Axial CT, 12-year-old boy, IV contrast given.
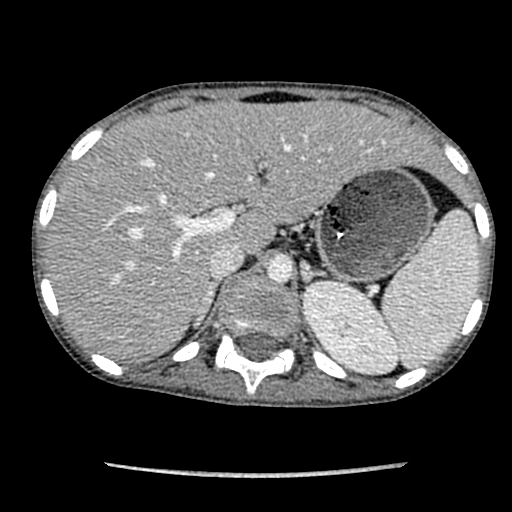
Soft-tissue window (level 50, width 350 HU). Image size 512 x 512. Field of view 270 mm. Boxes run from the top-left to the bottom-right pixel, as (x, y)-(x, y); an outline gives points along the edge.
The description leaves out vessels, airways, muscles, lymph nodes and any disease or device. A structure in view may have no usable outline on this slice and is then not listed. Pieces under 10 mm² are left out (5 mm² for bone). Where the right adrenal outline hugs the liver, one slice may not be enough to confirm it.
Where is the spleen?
Outline (453, 209) (466, 211) (473, 222) (479, 262) (476, 292) (458, 331) (445, 349) (430, 362) (407, 368) (400, 362) (398, 343) (384, 319) (382, 296) (397, 272) (422, 247) (442, 217).
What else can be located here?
Liver: outline (318, 100) (358, 104) (425, 133) (465, 182) (472, 207) (438, 178) (417, 167) (373, 164) (356, 169) (344, 176) (305, 218) (280, 225) (274, 238) (264, 247) (250, 253) (240, 250) (227, 252) (213, 267) (185, 331) (161, 355) (142, 362) (123, 362) (83, 347) (64, 323) (44, 262) (46, 233) (60, 185) (68, 171) (109, 131) (133, 118) (215, 101) (275, 104)
Right adrenal gland: outline (211, 280) (217, 280) (219, 282) (216, 292) (213, 301) (200, 326) (196, 329) (193, 323) (194, 318) (201, 299)
Spinal canal: (242, 332)-(273, 359)
Left adrenal gland: outline (302, 259) (305, 259) (313, 267) (325, 270) (327, 272) (326, 277) (316, 275) (308, 283) (304, 282) (301, 277) (299, 268) (299, 261)
Left kidney: outline (317, 280) (348, 284) (372, 302) (397, 345) (398, 362) (394, 369) (382, 375) (356, 373) (325, 351) (310, 328) (303, 308) (304, 291)
Stomach: outline (374, 167) (399, 168) (422, 184) (432, 205) (430, 228) (420, 246) (388, 275) (373, 281) (343, 280) (327, 269) (320, 256) (315, 235) (316, 221) (323, 204) (340, 183) (360, 170)
Bones: outline (52, 190) (54, 190) (56, 193) (55, 204) (50, 219) (44, 225) (40, 222) (39, 219) (40, 210) (44, 199); outline (45, 279) (48, 280) (54, 294) (58, 309) (57, 314) (54, 314) (50, 311) (43, 298) (41, 283); outline (97, 130) (101, 132) (97, 140) (81, 156) (77, 159) (72, 159) (72, 151) (79, 141) (89, 133); (92, 354)-(121, 374); (174, 342)-(198, 361); outline (225, 335) (231, 339) (235, 352) (251, 362) (260, 363) (272, 360) (278, 357) (281, 352) (290, 350) (293, 355) (291, 365) (288, 369) (285, 368) (279, 373) (265, 375) (252, 392) (248, 391) (245, 379) (238, 371) (224, 366) (219, 367) (216, 362) (216, 355); outline (315, 352) (319, 352) (329, 358) (342, 369) (345, 375) (343, 377) (336, 377) (326, 373) (319, 368) (316, 364) (314, 357); (396, 368)-(425, 387); (446, 147)-(467, 173); outline (477, 299) (481, 302) (481, 311) (479, 317) (473, 327) (467, 333) (462, 333) (462, 328) (465, 319) (472, 304); (475, 204)-(489, 237)
Skin surface: outline (208, 81) (321, 82) (383, 90) (415, 106) (462, 149) (489, 203) (495, 229) (495, 255) (491, 294) (481, 327) (464, 354) (444, 375) (417, 393) (388, 403) (335, 408) (255, 407) (213, 403) (114, 385) (87, 372) (65, 351) (41, 311) (32, 272) (32, 221) (46, 180) (82, 132) (124, 104) (165, 86)